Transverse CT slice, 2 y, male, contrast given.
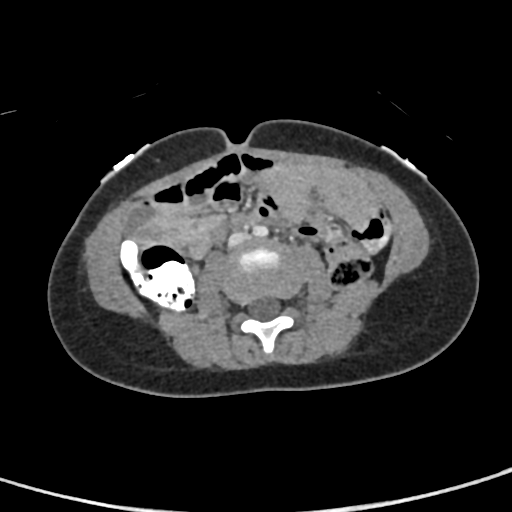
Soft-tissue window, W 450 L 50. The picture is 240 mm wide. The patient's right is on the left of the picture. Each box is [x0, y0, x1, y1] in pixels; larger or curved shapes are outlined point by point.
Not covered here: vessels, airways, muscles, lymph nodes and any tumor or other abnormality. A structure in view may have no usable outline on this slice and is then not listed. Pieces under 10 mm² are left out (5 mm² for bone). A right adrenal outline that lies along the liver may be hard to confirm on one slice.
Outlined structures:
| Structure | Location |
|---|---|
| Large intestine | outline 125,239 139,244 168,244 186,258 194,279 196,305 193,311 183,313 169,309 145,298 135,289 130,274 120,260 120,247; outline 381,207 386,210 391,220 391,236 384,247 371,257 373,262 371,275 361,283 347,289 332,288 323,252 326,225 336,223 360,229 370,217 379,212 |
| Small intestine | outline 232,151 347,170 372,188 380,205 359,227 327,215 318,240 302,239 277,225 249,221 229,233 197,261 190,260 169,243 140,242 124,235 124,216 139,200 |
| Bones | [241, 250, 277, 264]; outline 280,316 290,317 293,320 293,323 289,327 284,328 277,333 273,341 273,348 270,352 266,352 264,350 262,341 256,334 253,332 245,332 241,328 241,325 248,319 256,320 259,322 268,322 |
| Skin surface | outline 272,120 315,122 377,144 400,158 441,193 469,235 479,272 475,303 459,334 438,355 398,375 309,391 267,390 217,397 164,397 115,385 81,367 68,354 52,325 48,310 48,280 58,249 90,195 116,171 128,166 165,136 190,128 213,128 232,142 240,143 257,126 |